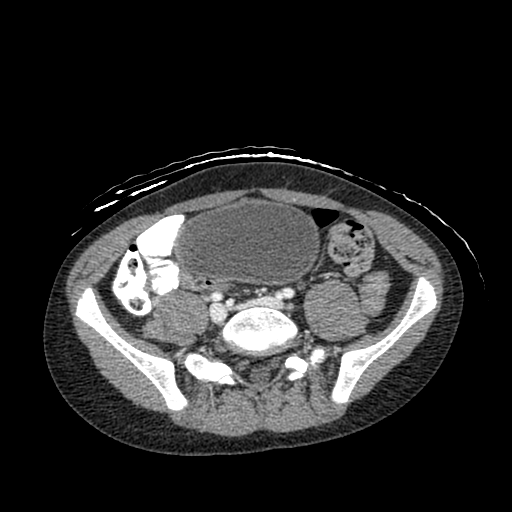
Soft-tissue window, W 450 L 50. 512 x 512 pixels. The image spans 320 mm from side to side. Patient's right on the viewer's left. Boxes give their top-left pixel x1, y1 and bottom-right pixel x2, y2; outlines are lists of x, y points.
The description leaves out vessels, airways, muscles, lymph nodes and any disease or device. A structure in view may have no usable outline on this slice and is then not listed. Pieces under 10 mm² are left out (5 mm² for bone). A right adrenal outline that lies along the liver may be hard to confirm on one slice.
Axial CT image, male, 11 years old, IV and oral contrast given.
Structures:
| Structure | Location |
|---|---|
| Small intestine | outline [172, 215, 182, 215, 184, 217, 173, 237, 170, 249, 170, 257, 178, 266, 178, 287, 173, 291, 160, 295, 155, 293, 152, 288, 148, 267, 140, 251, 137, 238, 153, 224] |
| Large intestine | x1=111 y1=242 x2=152 y2=316; outline [180, 269, 202, 278, 227, 280, 231, 282, 233, 286, 226, 291, 201, 292, 184, 289, 180, 285]; outline [313, 207, 333, 209, 347, 214, 366, 225, 373, 234, 374, 258, 366, 273, 387, 271, 390, 282, 384, 305, 376, 316, 366, 315, 361, 308, 359, 285, 363, 276, 348, 276, 328, 253, 325, 235, 311, 215] |
| Urinary bladder | outline [251, 201, 289, 206, 312, 221, 317, 232, 317, 250, 311, 265, 302, 275, 285, 283, 266, 284, 210, 276, 179, 263, 174, 253, 174, 241, 182, 225, 214, 210] |
| Skeleton | outline [87, 288, 91, 289, 105, 321, 122, 339, 142, 352, 166, 359, 173, 364, 175, 384, 187, 402, 181, 409, 173, 410, 169, 408, 161, 392, 151, 380, 102, 335, 76, 315, 78, 300]; x1=185 y1=354 x2=234 y2=384; x1=222 y1=307 x2=297 y2=351; x1=285 y1=355 x2=307 y2=379; x1=310 y1=349 x2=323 y2=364; outline [421, 277, 433, 288, 436, 297, 435, 306, 414, 322, 367, 366, 354, 384, 347, 401, 336, 402, 332, 398, 332, 392, 338, 379, 342, 356, 346, 352, 373, 345, 387, 336, 406, 315, 418, 280] |
| Outer skin contour | outline [261, 156, 284, 156, 329, 168, 399, 205, 441, 241, 457, 266, 463, 290, 459, 324, 445, 358, 422, 389, 395, 412, 360, 431, 321, 443, 238, 455, 170, 455, 139, 449, 109, 437, 69, 405, 58, 390, 46, 362, 44, 319, 62, 263, 86, 234, 138, 194, 204, 164] |